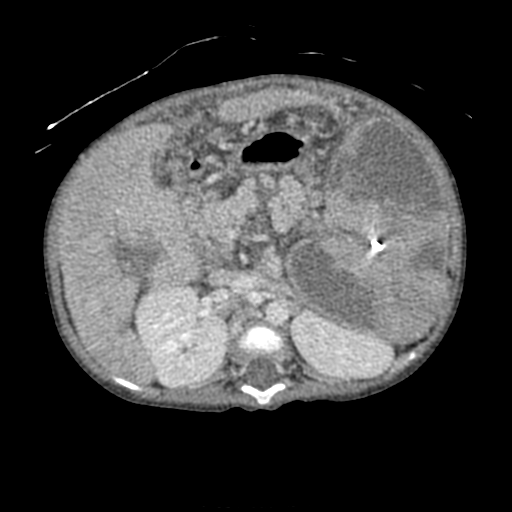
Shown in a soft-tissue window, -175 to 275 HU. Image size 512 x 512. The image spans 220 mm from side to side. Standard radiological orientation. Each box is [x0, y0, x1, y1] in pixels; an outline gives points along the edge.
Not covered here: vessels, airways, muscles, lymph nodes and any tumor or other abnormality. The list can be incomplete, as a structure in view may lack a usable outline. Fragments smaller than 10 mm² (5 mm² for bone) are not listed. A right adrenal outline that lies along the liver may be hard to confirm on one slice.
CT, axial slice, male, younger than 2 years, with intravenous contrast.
Outlined structures:
[{"structure": "vertebral canal", "location": ["[245, 358, 276, 389]"]},
{"structure": "liver", "location": ["outline 150,123 173,129 161,149 161,161 154,157 150,163 163,193 170,191 177,198 195,251 197,276 189,283 153,286 148,270 159,256 158,252 142,246 116,249 119,270 139,283 131,315 131,330 154,372 151,382 141,384 104,368 84,346 64,292 59,234 69,190 90,155 111,138", "[216, 87, 334, 120]"]},
{"structure": "spleen", "location": ["outline 377,115 401,127 421,149 441,184 448,215 449,292 445,305 433,328 423,338 403,345 317,311 294,289 285,268 286,255 298,240 321,236 326,230 326,179 340,145 355,126"]},
{"structure": "stomach", "location": ["outline 280,127 297,130 312,139 309,151 297,164 286,170 265,169 248,173 238,172 229,167 228,160 232,152 241,143 261,132"]},
{"structure": "pancreas", "location": ["outline 247,177 256,179 255,196 259,205 254,214 243,224 235,226 227,232 227,236 236,242 233,249 222,253 193,238 189,233 188,225 199,208 207,202 218,203 227,197 233,196", "[268, 173, 306, 234]"]},
{"structure": "duodenum", "location": ["[182, 196, 198, 220]"]},
{"structure": "small bowel", "location": ["outline 208,106 214,107 218,119 237,122 241,139 238,142 222,139 216,144 216,147 223,152 222,155 211,151 203,156 205,167 197,179 198,183 202,188 211,185 219,186 222,190 222,198 219,201 205,200 200,203 193,194 186,194 180,200 170,187 163,189 152,161 154,159 160,164 164,158 163,149 175,130 187,131 197,126 204,119 204,109"]},
{"structure": "large bowel", "location": ["[175, 109, 203, 128]"]},
{"structure": "right kidney", "location": ["outline 159,287 192,289 198,296 196,318 215,316 225,324 228,338 225,359 204,381 171,387 162,384 158,378 154,363 140,339 135,315 144,296"]},
{"structure": "left kidney", "location": ["outline 303,310 359,334 386,342 393,349 391,364 382,373 370,377 337,377 317,370 301,355 290,334 293,320"]},
{"structure": "bone", "location": ["[115, 378, 139, 389]", "[241, 326, 281, 351]", "[241, 383, 285, 403]"]},
{"structure": "body surface (skin)", "location": ["outline 275,73 319,76 364,90 406,115 440,150 457,185 466,229 465,276 453,319 439,344 416,370 386,389 357,399 295,402 262,410 207,412 155,407 121,398 81,368 56,327 43,263 44,225 53,195 80,152 108,128 142,106 191,88"]}]